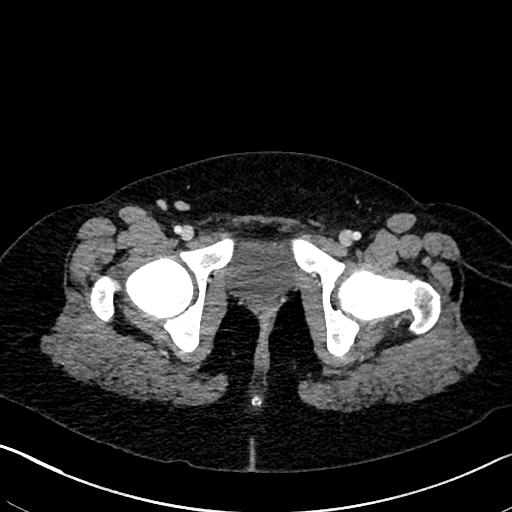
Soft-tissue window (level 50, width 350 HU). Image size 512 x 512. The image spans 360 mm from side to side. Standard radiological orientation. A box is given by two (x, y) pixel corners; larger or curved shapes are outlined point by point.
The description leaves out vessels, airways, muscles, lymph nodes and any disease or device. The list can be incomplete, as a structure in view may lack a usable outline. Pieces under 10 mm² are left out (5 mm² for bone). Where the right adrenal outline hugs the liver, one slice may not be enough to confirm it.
Pediatric CT, axial slice, 9 y, female, contrast given.
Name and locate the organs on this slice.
| Label | Position |
|---|---|
| Right proximal femur | (91, 276)-(121, 322); outline (162, 258) (173, 260) (182, 266) (189, 275) (193, 288) (192, 298) (187, 307) (180, 313) (165, 318) (150, 315) (139, 308) (129, 296) (126, 288) (127, 278) (135, 270); about 19.9 cm² on this slice |
| Urinary bladder | outline (244, 241) (284, 242) (291, 249) (294, 259) (294, 281) (292, 286) (277, 299) (266, 302) (253, 301) (228, 291) (225, 279) (226, 270) (237, 247); about 17.7 cm² on this slice |
| Rectum | (258, 308)-(272, 332); about 1.3 cm² on this slice |
| Left proximal femur | outline (359, 270) (366, 270) (387, 279) (421, 280) (427, 283) (439, 295) (441, 309) (435, 324) (428, 331) (417, 334) (409, 329) (410, 324) (415, 320) (410, 309) (371, 319) (360, 319) (344, 311) (339, 299) (339, 288) (353, 272); about 20.3 cm² on this slice |
| Other bones | outline (224, 239) (229, 239) (232, 242) (231, 256) (225, 265) (211, 270) (207, 275) (198, 344) (191, 351) (184, 351) (174, 342) (164, 327) (168, 320) (181, 315) (192, 306) (197, 301) (199, 295) (196, 275) (180, 254) (210, 246); outline (299, 239) (312, 244) (344, 265) (343, 270) (333, 283) (329, 301) (332, 309) (334, 311) (339, 310) (347, 318) (354, 321) (358, 325) (358, 330) (352, 344) (341, 356) (331, 353) (327, 348) (321, 276) (316, 271) (309, 272) (304, 270) (296, 261) (293, 243) |
| Outer skin contour | outline (265, 151) (299, 152) (344, 162) (395, 184) (418, 200) (444, 202) (471, 210) (510, 237) (510, 407) (490, 414) (449, 439) (391, 459) (316, 473) (242, 475) (202, 471) (183, 463) (156, 463) (140, 459) (79, 437) (0, 397) (1, 252) (37, 221) (61, 208) (96, 202) (136, 180) (206, 158) |